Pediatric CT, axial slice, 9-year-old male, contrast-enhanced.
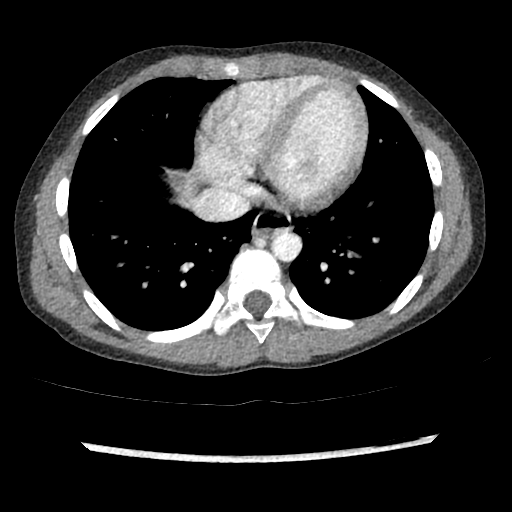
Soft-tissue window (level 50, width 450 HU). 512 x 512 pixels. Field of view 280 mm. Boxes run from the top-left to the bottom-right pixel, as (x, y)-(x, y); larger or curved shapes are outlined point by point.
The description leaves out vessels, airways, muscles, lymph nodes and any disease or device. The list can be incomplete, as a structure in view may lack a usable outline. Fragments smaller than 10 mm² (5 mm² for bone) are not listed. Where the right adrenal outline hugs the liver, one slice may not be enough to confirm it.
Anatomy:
| Structure | Location |
|---|---|
| Right lung | outline (157, 78) (230, 82) (199, 110) (193, 128) (190, 162) (155, 164) (153, 178) (159, 197) (166, 205) (210, 224) (233, 222) (249, 212) (254, 215) (249, 226) (249, 239) (228, 250) (227, 273) (214, 289) (203, 312) (178, 327) (143, 329) (117, 317) (86, 280) (70, 236) (68, 200) (74, 169) (88, 135) (127, 94) with a hole (188, 259) (195, 265) (186, 274) (177, 274) (179, 266) with a hole (144, 279) (148, 279) (150, 283) (144, 290) (140, 290) (139, 286) |
| Liver | (168, 169)-(199, 204) |
| Heart | outline (308, 74) (322, 74) (354, 87) (366, 111) (367, 142) (363, 160) (350, 184) (336, 199) (318, 211) (298, 215) (280, 205) (257, 203) (232, 189) (198, 180) (195, 172) (196, 132) (204, 110) (216, 97) (241, 81) |
| Vertebral canal | (243, 290)-(270, 314) |
| Esophagus | (252, 206)-(291, 239) |
| Left lung | outline (360, 87) (390, 106) (417, 141) (431, 183) (433, 214) (423, 260) (408, 283) (378, 311) (360, 317) (343, 317) (329, 315) (309, 305) (290, 277) (290, 266) (304, 247) (304, 239) (295, 230) (295, 221) (317, 216) (332, 206) (362, 171) (370, 122) with a hole (373, 235) (380, 237) (378, 244) (369, 242) with a hole (346, 247) (360, 251) (365, 257) (362, 260) (340, 257) (337, 254) with a hole (322, 260) (329, 264) (327, 272) (319, 271) |
| Bone | (55, 178)-(68, 215); outline (62, 234) (65, 234) (68, 237) (73, 248) (76, 264) (76, 267) (73, 271) (65, 262) (59, 247) (59, 237); outline (114, 95) (117, 96) (116, 101) (87, 133) (83, 133) (84, 126) (88, 118) (103, 103); outline (85, 290) (91, 293) (111, 314) (119, 329) (113, 328) (95, 313) (84, 297); outline (247, 249) (264, 250) (273, 257) (279, 268) (278, 280) (285, 290) (284, 297) (297, 313) (297, 319) (290, 315) (264, 317) (272, 299) (267, 292) (253, 289) (244, 295) (242, 301) (243, 307) (252, 318) (238, 319) (221, 334) (216, 332) (212, 322) (199, 333) (175, 342) (154, 342) (147, 338) (151, 333) (174, 330) (197, 320) (209, 308) (217, 291) (224, 297) (217, 311) (219, 313) (228, 301) (227, 292) (234, 261); (225, 63)-(238, 75); (247, 322)-(273, 343); outline (293, 287) (295, 288) (300, 298) (314, 310) (327, 316) (348, 320) (353, 324) (347, 328) (334, 329) (322, 326) (315, 326) (306, 323) (302, 319) (298, 307) (289, 298) (289, 293); outline (361, 80) (367, 80) (385, 90) (395, 99) (397, 106) (391, 105) (383, 100) (368, 89) (361, 82); outline (419, 275) (422, 277) (422, 280) (417, 291) (405, 305) (396, 312) (391, 313) (390, 311) (400, 294) (411, 281); (425, 150)-(442, 185); (429, 212)-(443, 249) |
| Body surface (skin) | outline (289, 41) (337, 44) (375, 58) (426, 98) (467, 145) (483, 184) (485, 239) (479, 265) (461, 292) (423, 323) (355, 355) (312, 367) (264, 367) (221, 375) (179, 373) (96, 355) (71, 344) (39, 319) (25, 303) (18, 282) (14, 237) (16, 205) (38, 152) (80, 91) (114, 62) (150, 48) (174, 45) (239, 48) |